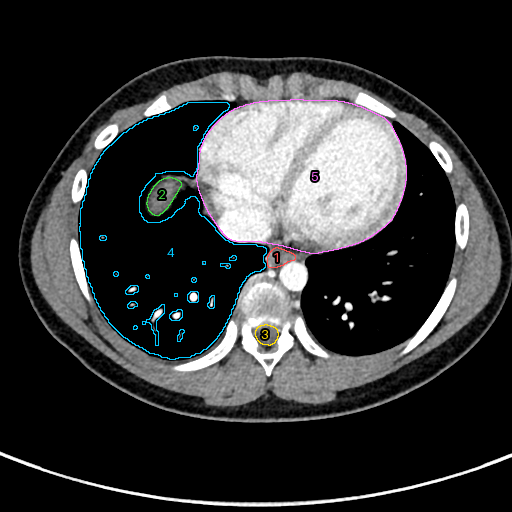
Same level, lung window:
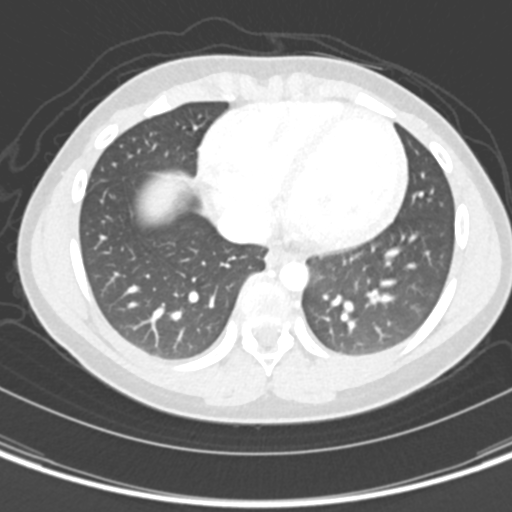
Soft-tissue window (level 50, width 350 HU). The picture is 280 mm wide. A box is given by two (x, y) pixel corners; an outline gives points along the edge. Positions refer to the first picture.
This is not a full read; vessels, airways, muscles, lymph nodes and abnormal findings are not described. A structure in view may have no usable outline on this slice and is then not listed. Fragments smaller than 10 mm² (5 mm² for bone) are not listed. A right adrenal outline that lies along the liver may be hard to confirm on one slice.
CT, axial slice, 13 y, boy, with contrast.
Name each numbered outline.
1: esophagus
2: liver
3: vertebral canal
4: right lung
5: heart
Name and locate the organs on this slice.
Vertebral canal: (255, 324)-(278, 345)
Right lung: outline (187, 102) (227, 102) (229, 107) (203, 135) (197, 147) (197, 168) (193, 176) (183, 171) (156, 173) (139, 197) (141, 215) (148, 222) (159, 222) (170, 217) (185, 199) (195, 196) (199, 201) (199, 213) (226, 240) (234, 244) (263, 246) (266, 253) (263, 256) (265, 267) (246, 277) (217, 338) (200, 353) (169, 359) (149, 353) (123, 337) (100, 310) (82, 260) (80, 208) (90, 173) (109, 145) (135, 124) with a hole (131, 285) (136, 285) (138, 290) (127, 294) (125, 291) with a hole (191, 291) (198, 293) (196, 302) (187, 299) with a hole (162, 304) (164, 312) (156, 320) (156, 345) (155, 334) (146, 320) with a hole (178, 309) (182, 316) (172, 320) (169, 315)
Left lung: outline (396, 124) (412, 134) (432, 154) (449, 183) (455, 208) (449, 272) (432, 310) (408, 337) (371, 353) (334, 351) (312, 332) (302, 309) (302, 293) (310, 279) (306, 262) (312, 256) (341, 252) (367, 242) (393, 221) (408, 183) (408, 162) with a hole (373, 289) (390, 295) (392, 299) (372, 304) (367, 293) with a hole (337, 295) (342, 297) (342, 301) (333, 306) (331, 301) with a hole (344, 301) (350, 301) (354, 306) (349, 314) (355, 323) (351, 330) (340, 318)
Heart: outline (290, 99) (352, 103) (384, 117) (392, 126) (406, 165) (403, 194) (392, 219) (363, 241) (318, 253) (260, 241) (235, 241) (222, 233) (208, 213) (196, 181) (199, 152) (208, 131) (222, 116) (239, 106)
Esophagus: (267, 247)-(295, 267)
Liver: (146, 177)-(181, 215)
Bone: outline (72, 241) (74, 241) (77, 244) (79, 250) (79, 255) (87, 287) (87, 294) (85, 294) (82, 291) (72, 265) (72, 259) (70, 255) (70, 244); (72, 171)-(85, 200); (95, 125)-(117, 147); (146, 96)-(168, 115); outline (230, 323) (233, 323) (235, 325) (237, 332) (233, 344) (227, 353) (220, 359) (199, 369) (181, 370) (178, 368) (179, 366) (197, 360) (214, 350) (223, 340); outline (260, 317) (263, 318) (263, 320) (251, 329) (251, 333) (257, 343) (257, 350) (260, 353) (269, 354) (277, 350) (278, 339) (286, 324) (289, 325) (288, 332) (292, 338) (291, 346) (282, 354) (269, 373) (267, 373) (260, 362) (245, 349) (242, 342) (243, 326) (250, 318); (245, 283)-(271, 302); outline (298, 319) (302, 321) (307, 334) (313, 342) (325, 353) (325, 355) (317, 355) (309, 351) (301, 342) (294, 328) (296, 321); outline (361, 93) (373, 98) (387, 107) (393, 113) (393, 115) (384, 115) (358, 103) (356, 99) (358, 95); outline (452, 281) (455, 283) (455, 288) (449, 304) (442, 316) (429, 333) (419, 343) (411, 349) (407, 350) (406, 348) (408, 344) (430, 316) (448, 285); outline (432, 143) (436, 143) (441, 146) (449, 156) (451, 161) (451, 168) (448, 171) (440, 164) (432, 152) (430, 148) (430, 145); (456, 205)-(468, 246)
Body surface (skin): outline (198, 56) (311, 56) (349, 62) (404, 88) (434, 110) (457, 133) (510, 216) (511, 228) (510, 299) (485, 334) (458, 361) (424, 385) (370, 409) (311, 421) (242, 423) (180, 415) (135, 399) (95, 375) (48, 332) (30, 303) (18, 265) (22, 222) (40, 181) (76, 129) (113, 92) (147, 70)